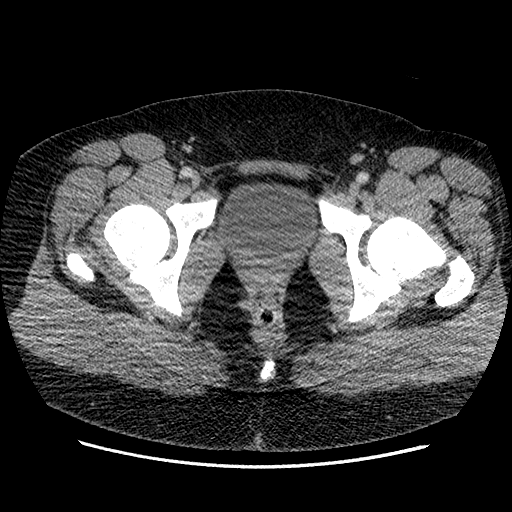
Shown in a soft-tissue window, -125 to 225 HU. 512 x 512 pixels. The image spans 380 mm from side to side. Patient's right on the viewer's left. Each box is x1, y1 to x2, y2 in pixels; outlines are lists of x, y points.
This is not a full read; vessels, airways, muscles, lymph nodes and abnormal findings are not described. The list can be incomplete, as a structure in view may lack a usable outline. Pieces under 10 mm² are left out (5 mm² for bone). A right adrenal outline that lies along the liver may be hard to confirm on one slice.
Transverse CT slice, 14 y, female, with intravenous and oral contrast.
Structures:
- Right femoral head: outline [73, 252, 80, 255, 90, 267, 92, 272, 91, 279, 83, 279, 69, 268, 67, 264, 67, 258, 69, 254]; outline [132, 205, 144, 205, 156, 211, 167, 225, 169, 242, 159, 261, 141, 269, 130, 270, 121, 263, 107, 241, 104, 230, 108, 220, 115, 212]; about 20.4 cm² on this slice
- Urinary bladder: outline [257, 184, 280, 184, 296, 188, 314, 202, 319, 211, 319, 224, 305, 244, 284, 252, 258, 253, 224, 242, 219, 229, 222, 210, 238, 188]; about 31.6 cm² on this slice
- Rectum: outline [262, 294, 270, 294, 274, 296, 279, 306, 279, 318, 277, 324, 267, 335, 262, 335, 258, 331, 253, 316, 254, 303]; about 4.9 cm² on this slice
- Left femoral head: outline [392, 218, 404, 218, 418, 225, 443, 252, 443, 262, 422, 270, 406, 281, 397, 281, 380, 275, 370, 262, 367, 252, 368, 240, 377, 228]; outline [455, 257, 462, 258, 466, 262, 473, 275, 471, 290, 464, 298, 458, 302, 450, 305, 441, 306, 436, 302, 434, 296, 449, 279, 451, 273, 450, 262]; about 25.5 cm² on this slice
- Other bones: outline [211, 199, 216, 202, 211, 223, 198, 228, 193, 233, 178, 276, 177, 294, 182, 310, 179, 315, 172, 314, 157, 305, 145, 287, 129, 279, 130, 273, 160, 261, 168, 261, 177, 251, 176, 229, 165, 212, 169, 207, 174, 203, 190, 204]; x1=261 y1=361 x2=273 y2=378; outline [321, 200, 347, 209, 358, 216, 366, 215, 369, 218, 372, 223, 363, 231, 359, 239, 358, 259, 364, 267, 370, 264, 380, 276, 396, 281, 400, 286, 400, 290, 388, 298, 393, 301, 382, 301, 373, 313, 357, 321, 349, 320, 349, 311, 354, 302, 354, 286, 346, 260, 346, 241, 339, 232, 331, 232, 323, 224, 320, 210]
- Outer skin contour: outline [258, 89, 297, 90, 370, 106, 422, 128, 467, 136, 480, 142, 488, 151, 510, 218, 510, 294, 495, 345, 483, 372, 461, 407, 447, 419, 385, 441, 321, 453, 269, 455, 253, 451, 203, 451, 151, 443, 94, 427, 52, 407, 36, 386, 16, 344, 1, 293, 1, 218, 21, 157, 31, 147, 57, 133, 148, 104, 187, 96]